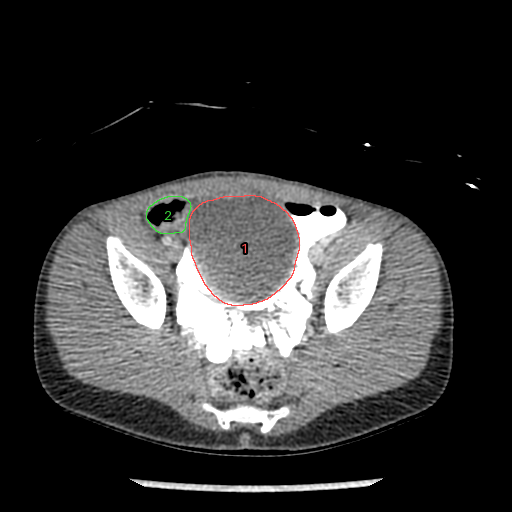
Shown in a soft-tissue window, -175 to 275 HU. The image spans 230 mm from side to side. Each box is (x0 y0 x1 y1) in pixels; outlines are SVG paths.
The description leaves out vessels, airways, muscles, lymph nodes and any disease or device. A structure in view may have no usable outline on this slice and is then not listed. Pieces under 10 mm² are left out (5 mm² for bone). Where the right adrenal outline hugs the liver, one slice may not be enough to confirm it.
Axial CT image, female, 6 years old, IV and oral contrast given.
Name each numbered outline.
1: urinary bladder
2: large intestine
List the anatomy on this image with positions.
| Label | Position |
|---|---|
| Large intestine | (146 196 191 233); 2.8 cm² |
| Small intestine | outline M290 200L333 205L340 208L345 216L342 228L318 242L309 253L315 289L301 336L292 353L286 357L273 352H249L213 366L207 361L196 338L176 320L177 263L180 255L186 250L193 252L203 282L220 301L248 305L269 300L289 284L300 255L298 224L282 206Z; 22.0 cm² |
| Urinary bladder | outline M244 195L261 196L285 210L295 224L299 250L293 273L279 290L256 303L231 305L211 293L196 268L191 255L189 218L202 202Z; 19.9 cm² |
| Rectum | outline M262 351L269 352L279 358L285 369L284 384L271 398L264 401L232 402L219 400L211 393L207 385V373L212 367L240 352Z; 6.7 cm² |
| Bones | outline M111 236L117 237L125 248L149 267L161 282L166 300L161 329L153 330L137 322L119 298L112 282L107 255L106 240Z; outline M204 403L209 404L213 408L224 412L228 410H235L239 407L244 406L251 407L257 410H265L268 412H272L286 407L288 408L289 412L285 416L280 417L273 426L266 432H263L261 430L263 424L260 421L252 423L231 420L229 422V427L225 429L218 422L217 417L212 411L204 409L202 405Z; outline M369 243L380 244L382 248L378 277L371 299L350 326L336 334L326 331L323 311L326 290L334 276L361 253Z |
| Skin surface | outline M222 170L276 176L379 204L407 217L428 236L445 266L453 302L450 373L443 391L432 405L409 420L344 445L310 453H287L196 451L167 447L81 418L52 399L36 369L33 318L40 271L60 231L75 215L93 204L185 176Z |